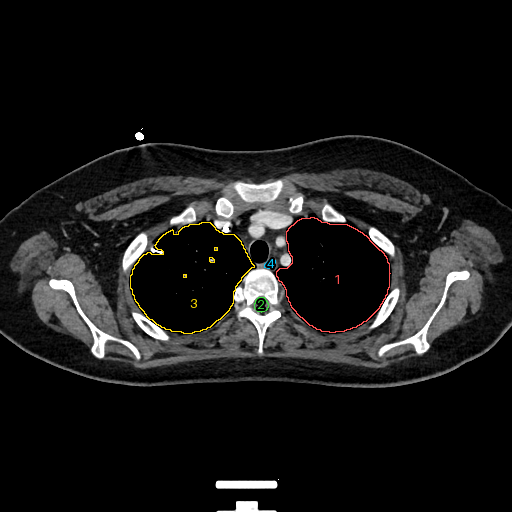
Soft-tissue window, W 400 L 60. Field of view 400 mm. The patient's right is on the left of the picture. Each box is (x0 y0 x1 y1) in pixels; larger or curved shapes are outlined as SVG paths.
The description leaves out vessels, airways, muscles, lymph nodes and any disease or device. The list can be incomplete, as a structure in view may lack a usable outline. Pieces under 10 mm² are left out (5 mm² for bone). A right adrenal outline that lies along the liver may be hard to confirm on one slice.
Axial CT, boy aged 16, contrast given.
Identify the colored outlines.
1: left lung
2: spinal canal
3: right lung
4: esophagus
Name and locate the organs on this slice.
Spinal canal: (254 297 268 312)
Right lung: outline M201 222H210L224 234H234L254 267L235 287L229 310L210 327L192 333L171 331L149 319L139 307L130 288V275L143 254L163 253L154 245L163 234L172 229L177 234L182 227Z
Left lung: outline M310 217L357 229L387 258L390 273L387 294L379 308L356 327L329 332L309 325L291 307L286 290L276 276L279 268H286L292 262L286 231L297 220Z
Esophagus: (264 258 275 268)
Bones: outline M52 279L68 280L74 287L77 302L84 315L100 331L114 338L107 339L104 342L103 355L101 357L97 356L92 351V347L94 344V336L90 327L78 312L72 297L67 291L63 289H55L51 287L49 282Z; outline M120 340L129 342L134 346L138 352L139 357H137Z; outline M141 234H143L146 237L147 243L143 251L124 269V255L131 243Z; outline M134 313L140 314L157 326L167 336V338L159 339L148 334L140 327L135 320L133 316Z; outline M189 208H192L195 214V218L193 220H184L173 223L171 222V220L174 218L183 217Z; (216 198 233 216); (234 269 277 305); (235 181 281 201); outline M247 307L261 316H264L274 310H277L280 313V316L271 322L265 329L261 345V351H259L260 346L257 328L250 319L239 314L243 309Z; (290 197 302 211); outline M325 206L330 207L340 216H342L344 220L342 221L324 219L322 211Z; outline M372 228L378 231L391 243L393 246L392 254L379 246L370 237L369 232Z; outline M395 289H397L399 292L397 300L392 310L381 323L372 327L385 300L390 293Z; outline M453 271H466L469 273V276L465 280H454L448 286L445 292L444 302L432 318L426 331L425 340L428 344V347L424 351L419 353L416 351L415 346L412 343H400L380 354V349L385 345L402 342L410 338L415 335L427 323L439 305L444 294L447 275Z
Skin surface: outline M350 134L383 138L412 148L510 206L511 327L478 357L442 375L392 387H339L284 380L125 385L92 379L57 367L31 355L0 334V218L41 188L101 156L151 142L185 144L215 151H268Z